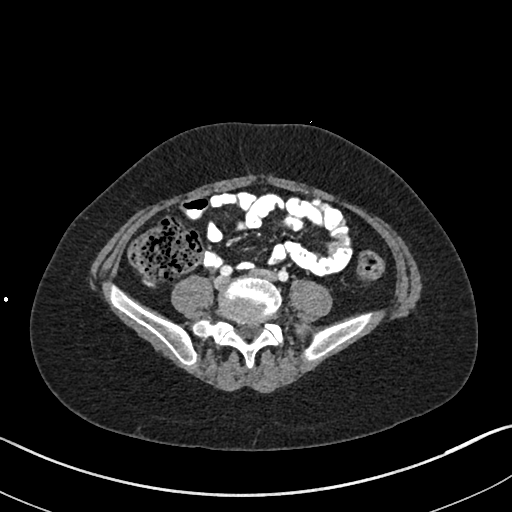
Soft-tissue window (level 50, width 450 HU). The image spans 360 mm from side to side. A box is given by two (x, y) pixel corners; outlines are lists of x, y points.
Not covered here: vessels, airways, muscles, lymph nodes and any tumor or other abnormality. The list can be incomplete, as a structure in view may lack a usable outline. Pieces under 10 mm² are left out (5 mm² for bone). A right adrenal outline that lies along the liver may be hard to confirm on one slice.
Axial CT, 13-year-old male, with contrast.
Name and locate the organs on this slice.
Large intestine at outline (171, 212) (175, 213) (188, 228) (199, 230) (204, 256) (193, 269) (160, 287) (152, 288) (142, 282) (141, 272) (128, 261) (128, 246) (134, 237) (156, 225); (356, 249)-(385, 281). Small intestine at outline (240, 192) (254, 196) (272, 193) (282, 200) (289, 197) (314, 197) (335, 207) (343, 214) (349, 230) (351, 258) (341, 271) (330, 275) (319, 275) (300, 267) (287, 253) (283, 261) (268, 265) (275, 244) (287, 240) (299, 242) (301, 248) (324, 257) (333, 238) (326, 229) (305, 217) (301, 228) (289, 228) (283, 222) (288, 213) (279, 208) (271, 210) (260, 227) (241, 231) (236, 230) (235, 226) (238, 220) (244, 220) (244, 212) (233, 203) (211, 206) (198, 218) (188, 217) (180, 208) (181, 202) (187, 199); (203, 250)-(222, 267); (207, 220)-(222, 242); (236, 261)-(254, 269). The skeleton is at outline (113, 286) (146, 311) (180, 327) (187, 334) (191, 342) (191, 346) (196, 354) (195, 361) (191, 364) (181, 361) (168, 345) (156, 334) (116, 307) (111, 300); outline (203, 320) (207, 321) (213, 326) (219, 322) (229, 324) (233, 328) (234, 333) (248, 345) (253, 343) (259, 337) (265, 329) (266, 324) (275, 324) (278, 326) (281, 330) (282, 338) (281, 341) (275, 345) (267, 344) (259, 348) (253, 356) (253, 364) (251, 367) (248, 367) (244, 355) (236, 347) (228, 344) (220, 344) (216, 342) (212, 335) (204, 336) (195, 333) (194, 325); outline (244, 278) (258, 278) (261, 280) (266, 280) (277, 290) (281, 300) (279, 305) (273, 312) (265, 315) (263, 312) (266, 305) (262, 302) (256, 303) (250, 298) (239, 296) (236, 296) (231, 299) (226, 295) (228, 288) (233, 282); outline (367, 314) (370, 315) (367, 322) (357, 333) (314, 359) (309, 359) (306, 356) (306, 350) (312, 344) (314, 337) (318, 333) (332, 326). Outer skin contour: outline (224, 122) (304, 124) (327, 130) (388, 166) (427, 207) (459, 256) (471, 287) (477, 319) (477, 349) (473, 366) (465, 383) (447, 402) (431, 413) (405, 421) (388, 431) (340, 445) (285, 452) (216, 451) (203, 447) (167, 447) (111, 433) (74, 413) (50, 390) (32, 352) (30, 316) (40, 281) (62, 236) (90, 203) (155, 147) (187, 130).